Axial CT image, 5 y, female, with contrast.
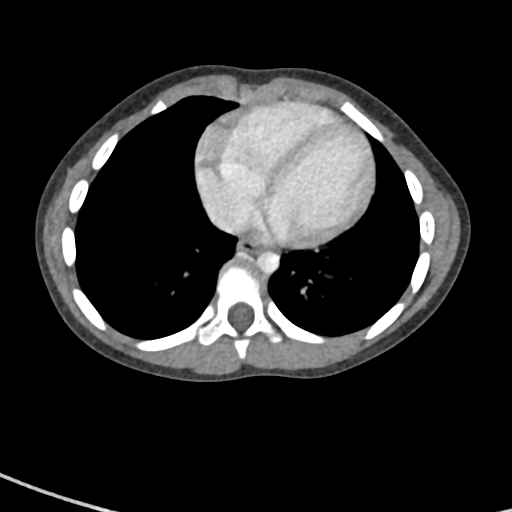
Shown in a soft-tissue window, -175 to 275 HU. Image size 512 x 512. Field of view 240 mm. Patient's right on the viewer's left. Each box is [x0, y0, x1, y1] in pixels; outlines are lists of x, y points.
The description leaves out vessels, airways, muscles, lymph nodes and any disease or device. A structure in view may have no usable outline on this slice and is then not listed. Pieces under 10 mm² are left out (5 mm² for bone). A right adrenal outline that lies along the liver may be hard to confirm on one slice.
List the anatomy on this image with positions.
| Organ or tissue | Where |
|---|---|
| Spinal canal | outline 238,303 245,303 249,305 253,313 253,319 251,323 245,330 241,332 231,325 228,317 229,309 |
| Right lung | outline 191,96 208,96 234,104 213,118 199,134 193,150 193,182 209,223 232,236 235,246 231,256 217,269 215,286 207,304 187,326 160,337 135,337 109,323 84,292 76,269 76,225 92,183 118,143 149,118 with a hole 169,271 162,283 151,287 155,279 |
| Left lung | outline 373,141 385,149 403,175 419,226 417,258 401,294 374,321 338,335 317,333 291,321 272,298 268,285 280,269 284,256 314,254 328,260 331,257 325,252 348,236 360,222 378,185 with a hole 319,268 334,273 339,282 335,284 320,278 316,273 with a hole 307,277 314,280 314,286 308,292 310,299 305,302 297,289 |
| Heart | outline 272,101 310,103 333,110 362,133 371,150 374,182 366,209 346,229 316,245 271,245 225,231 211,221 200,197 195,178 195,156 204,131 231,110 |
| Esophagus | [237, 240, 260, 254] |
| Bones | [62, 228, 75, 265]; [69, 180, 87, 212]; outline 75,289 79,290 86,297 98,313 103,322 104,329 100,329 94,325 80,309 74,299 73,291; [92, 135, 117, 168]; outline 209,306 211,306 213,310 213,315 198,326 195,331 195,335 191,339 162,350 149,351 143,350 138,347 137,345 141,342 164,338 188,328 201,317; [152, 101, 165, 113]; outline 231,267 245,270 257,282 263,316 269,324 272,333 257,331 247,335 246,331 254,322 254,309 245,301 237,301 227,311 227,321 236,334 232,336 222,333 211,343 205,345 200,342 198,331 206,327 217,315 220,296 218,291 219,281; [235, 340, 248, 357]; outline 270,302 272,302 283,316 292,324 321,338 323,341 319,343 305,342 288,336 269,315 268,306; outline 346,102 351,104 375,126 381,135 381,140 374,137 366,131 342,110 341,108; outline 400,303 403,304 403,308 399,315 378,334 373,337 367,338 367,333 371,327 394,306; [405, 170, 422, 203]; [411, 252, 429, 291]; [420, 212, 434, 243] |
| Skin surface | outline 202,65 307,68 339,76 366,90 393,110 449,173 467,207 469,242 461,268 448,293 411,334 367,361 326,376 262,375 224,381 187,381 146,373 118,363 94,350 67,325 48,292 36,254 36,215 48,180 80,136 124,98 161,76 |